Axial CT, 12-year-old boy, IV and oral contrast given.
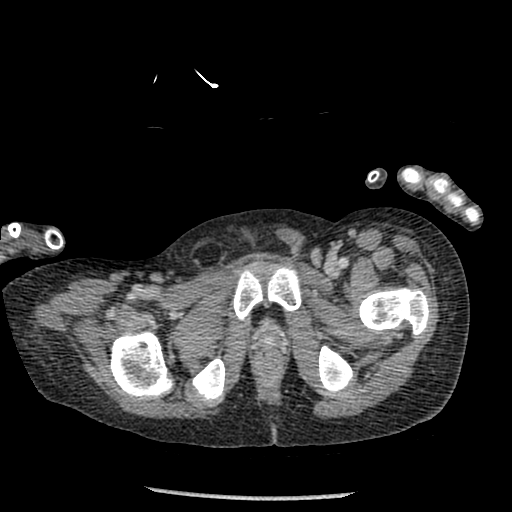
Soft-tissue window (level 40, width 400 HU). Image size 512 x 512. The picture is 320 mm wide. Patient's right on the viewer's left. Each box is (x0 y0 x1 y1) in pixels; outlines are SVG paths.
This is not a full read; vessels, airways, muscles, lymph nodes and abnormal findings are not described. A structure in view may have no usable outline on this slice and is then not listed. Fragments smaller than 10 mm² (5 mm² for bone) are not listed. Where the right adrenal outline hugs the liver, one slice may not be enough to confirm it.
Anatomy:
[{"structure": "rectum", "location": ["(254 350 283 389)"]},
{"structure": "right proximal femur", "location": ["outline M150 332L159 343L165 367L173 385L163 395L145 398L125 391L116 381L111 367L112 347L113 343L121 337Z"]},
{"structure": "left proximal femur", "location": ["(359 289 428 334)"]},
{"structure": "other bones", "location": ["(8 223 20 237)", "(46 231 61 249)", "(193 359 224 398)", "(233 271 262 319)", "(268 268 300 310)", "(319 346 352 390)", "(368 170 378 181)", "(403 169 418 182)", "(434 179 446 192)", "(450 195 461 205)", "(466 208 477 220)"]},
{"structure": "skin surface", "location": ["outline M376 206L412 210L433 222L459 258L469 298L467 342L459 376L449 399L432 417L399 433L329 446L221 449L161 443L110 427L48 399L33 381L14 339L2 292L26 264L19 260L1 263V228L12 222L55 228L63 238L65 253L71 257L138 260L157 254L195 226L227 214L284 208L336 219Z", "(364 166 388 190)", "outline M407 166H420L444 174L451 179L478 207L481 215L479 223L474 227H465L410 196L396 180L397 173Z"]}]